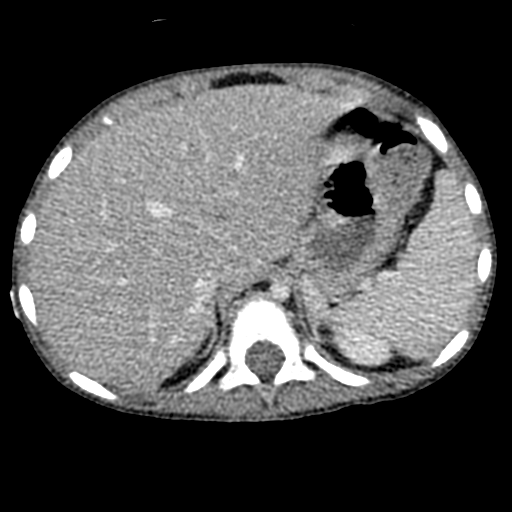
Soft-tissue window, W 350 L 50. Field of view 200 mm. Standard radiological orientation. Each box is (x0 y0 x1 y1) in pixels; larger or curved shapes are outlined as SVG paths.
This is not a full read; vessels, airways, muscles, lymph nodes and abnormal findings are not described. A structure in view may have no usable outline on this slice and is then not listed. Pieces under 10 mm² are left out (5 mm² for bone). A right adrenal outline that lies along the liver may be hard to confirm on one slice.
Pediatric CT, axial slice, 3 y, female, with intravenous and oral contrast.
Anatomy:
Spinal canal at (248 344 282 377). Liver at outline M256 85L302 89L335 97L345 104L318 132L307 202L289 247L278 258L240 275L218 290L213 304V322L205 341L185 364L165 379L146 387L124 389L106 385L77 371L60 356L45 335L30 287L32 241L40 212L53 188L90 142L122 120L193 94Z; about 92.8 cm² on this slice. Spleen: outline M443 169H448L455 177L473 220L476 239L473 290L465 314L447 344L434 355L415 356L370 331L335 323L323 312L367 288L395 263L430 208L437 174Z; about 20.8 cm² on this slice. Stomach: outline M338 145L369 150L385 161L398 195L400 224L391 248L378 264L350 292L333 298L298 263L293 248L313 212L316 179L322 159L330 148Z; about 17.2 cm² on this slice. The small intestine is at (345 107 392 143); about 1.8 cm² on this slice. The large intestine is at outline M395 128H402L413 134L425 143L432 153L431 165L419 197L412 210L408 213L405 211L400 189L392 169L381 154L386 139Z; about 3.9 cm² on this slice. The right adrenal gland is at (202 331 215 355). Left adrenal gland at (308 314 329 337). The left kidney is at (332 329 392 366); about 2.4 cm² on this slice. The skeleton is at (19 286 35 322); (21 214 35 242); (49 148 71 177); (70 372 114 398); outline M220 351L224 354L225 362L203 386L198 389L189 391V385L209 365Z; outline M260 299L272 302L284 314L298 343L297 354L300 361L313 372V377L293 378L277 383L275 377L286 357L278 344L264 338L254 341L244 354V363L256 376L257 382L241 383L224 389L220 386L222 379L233 365L229 348L238 312L249 302Z; outline M308 345H311L314 350L327 362L347 372H350L357 376H361L366 381L359 385H350L336 379L314 361L307 359L305 357V350Z; (418 118 447 151); (434 331 467 365); (465 185 481 212); (478 249 491 280). Outer skin contour: outline M252 62H323L362 70L409 92L441 121L481 185L497 246L493 291L475 341L450 371L414 393L299 419L251 423L160 419L124 413L81 397L65 387L40 360L12 305L10 270L14 234L20 211L38 171L58 141L89 110L119 90L172 72Z.